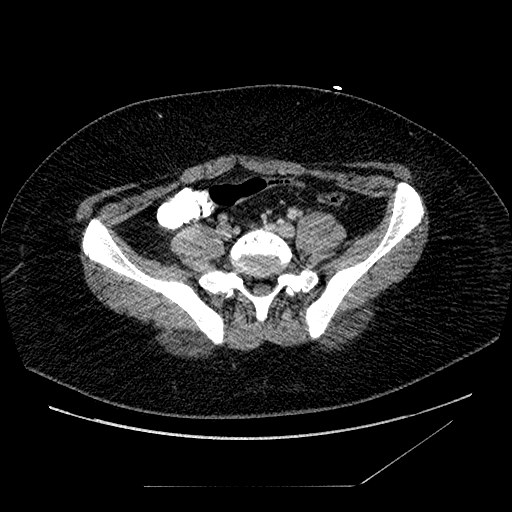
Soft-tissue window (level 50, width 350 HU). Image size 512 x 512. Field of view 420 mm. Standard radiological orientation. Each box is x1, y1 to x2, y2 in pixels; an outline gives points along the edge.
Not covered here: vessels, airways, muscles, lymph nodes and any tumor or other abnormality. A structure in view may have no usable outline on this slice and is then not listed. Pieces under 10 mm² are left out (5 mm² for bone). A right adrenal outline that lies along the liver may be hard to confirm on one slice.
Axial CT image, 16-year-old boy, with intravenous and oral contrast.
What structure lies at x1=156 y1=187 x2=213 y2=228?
Small intestine.
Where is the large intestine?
Outline [256, 175, 291, 177, 305, 182, 305, 186, 302, 190, 286, 186, 267, 187, 233, 206, 221, 205, 215, 202, 208, 194, 207, 189, 212, 185, 222, 183, 238, 183, 250, 176]; x1=316 y1=190 x2=345 y2=205.
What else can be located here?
- Bones: outline [93, 220, 99, 222, 106, 229, 124, 256, 141, 272, 156, 280, 173, 281, 188, 286, 221, 319, 223, 326, 221, 340, 217, 343, 213, 341, 183, 308, 161, 292, 93, 260, 83, 247, 86, 229]; outline [304, 271, 312, 272, 315, 275, 316, 281, 313, 286, 307, 290, 300, 289, 292, 293, 289, 293, 284, 286, 282, 287, 271, 299, 267, 312, 262, 319, 259, 319, 256, 316, 256, 308, 252, 300, 239, 289, 234, 288, 229, 295, 224, 291, 213, 292, 203, 287, 200, 283, 200, 279, 211, 272, 234, 274, 241, 280, 243, 288, 249, 295, 264, 297, 276, 289, 278, 286, 278, 279, 282, 275, 299, 275]; x1=232 y1=230 x2=291 y2=262; outline [402, 183, 410, 186, 419, 197, 423, 211, 419, 221, 354, 282, 341, 299, 323, 331, 313, 337, 306, 319, 308, 309, 320, 298, 330, 280, 338, 272, 367, 259, 382, 242, 393, 213, 398, 186]
- Skin surface: outline [258, 84, 293, 84, 338, 90, 368, 100, 438, 135, 476, 166, 501, 199, 510, 222, 510, 290, 496, 338, 467, 359, 380, 399, 324, 413, 249, 421, 187, 421, 134, 413, 99, 403, 31, 372, 12, 332, 2, 295, 0, 271, 1, 223, 28, 177, 67, 138, 113, 110, 161, 96]